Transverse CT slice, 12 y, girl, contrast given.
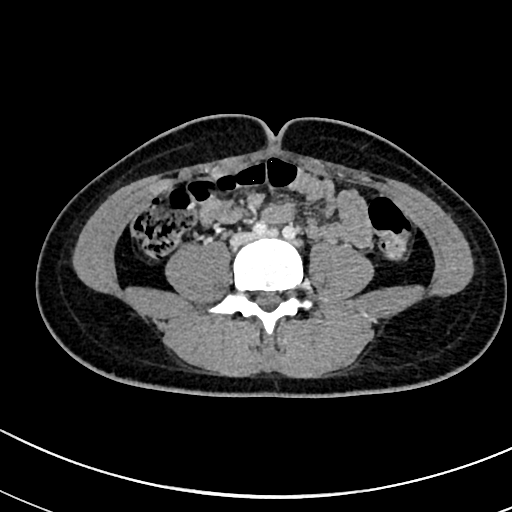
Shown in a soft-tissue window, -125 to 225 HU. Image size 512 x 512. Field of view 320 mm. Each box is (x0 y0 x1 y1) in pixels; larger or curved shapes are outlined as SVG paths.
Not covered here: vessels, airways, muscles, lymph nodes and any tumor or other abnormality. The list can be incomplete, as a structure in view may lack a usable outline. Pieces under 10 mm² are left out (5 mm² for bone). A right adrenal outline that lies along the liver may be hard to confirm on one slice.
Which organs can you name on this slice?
Small intestine and large intestine.
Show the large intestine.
Outline M172 186H181L190 195L197 208L198 221L183 234L180 244L174 251L162 259H153L139 248L129 230V225L134 215L146 202Z; outline M377 194L389 196L404 212L413 226L411 242L405 258L402 261H388L382 257L378 249L377 236L371 227L367 213L368 203L371 198Z; 22.0 cm².
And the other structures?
- Small intestine: outline M270 155L331 180L336 196L342 190L355 188L365 200V214L372 232L369 245L363 249L341 241L311 239L300 225L271 224L262 220L260 209L247 201L249 194L264 193L263 207L272 202L291 204L302 217L316 220L319 226L342 220L337 208L331 216L322 215L320 210L326 204L325 199L311 203L295 191L272 190L264 186L223 193L224 198L241 209V218L229 224L214 221L210 227H203L198 205L185 184L233 172Z; 32.3 cm²
- Bones: outline M229 295H242L247 300L255 303L263 311L268 313L275 310L282 302H285L291 298L297 300L300 304H303L306 301L310 303V305L308 307L300 305L297 307L296 312L293 315L285 314L279 317L275 321L272 331L268 333L262 320L255 314L245 316L238 310L231 313L211 311L212 308L221 303Z; outline M273 238L287 242L297 252L303 273L301 281L292 288L284 290L238 289L234 282L233 266L240 250L250 243Z
- Skin surface: outline M214 114H244L273 128L304 117L347 122L389 140L449 185L491 232L509 283L505 313L488 347L461 371L429 385L387 393L316 398L215 397L147 389L105 377L71 356L45 325L36 299V267L51 226L64 207L88 183L131 151L175 126Z